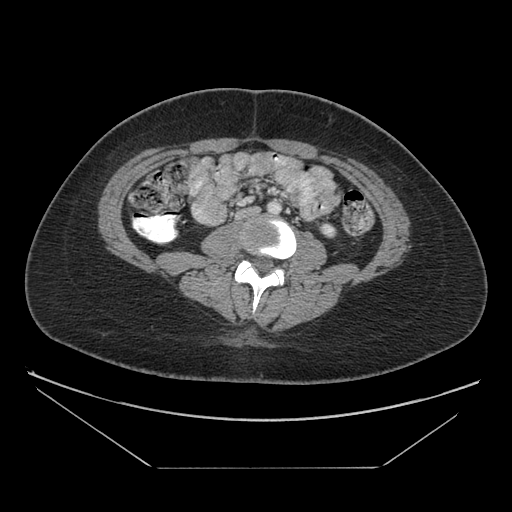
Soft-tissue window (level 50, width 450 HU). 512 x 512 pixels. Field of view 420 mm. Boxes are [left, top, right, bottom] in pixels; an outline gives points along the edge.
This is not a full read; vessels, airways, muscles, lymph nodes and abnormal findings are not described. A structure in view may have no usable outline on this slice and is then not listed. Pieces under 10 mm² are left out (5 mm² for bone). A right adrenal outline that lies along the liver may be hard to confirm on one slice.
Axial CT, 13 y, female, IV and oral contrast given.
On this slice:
[{"structure": "large bowel", "location": ["outline 189,156 197,156 199,159 187,175 183,203 184,222 181,232 167,244 144,239 132,227 128,194 150,172", "[342, 189, 375, 236]"]},
{"structure": "small bowel", "location": ["outline 262,151 297,158 303,162 305,171 315,165 329,169 340,195 336,206 314,220 304,221 274,178 253,176 243,179 225,203 224,222 218,225 196,222 186,199 188,176 194,166 205,156 211,156 217,166 222,154 246,152 253,155"]},
{"structure": "left kidney", "location": ["[321, 224, 335, 236]"]},
{"structure": "bone", "location": ["outline 243,261 248,262 260,278 269,275 277,269 280,269 283,272 283,283 268,286 261,293 255,309 253,307 254,290 251,284 248,282 238,282 235,279 235,272 237,267", "outline 273,221 284,222 293,232 296,242 296,248 295,251 286,258 274,257 261,252 262,248 275,247 280,243 280,234 278,228 272,223"]},
{"structure": "body surface (skin)", "location": ["outline 210,88 293,90 311,94 361,114 398,140 446,190 473,234 487,279 485,307 475,328 450,349 410,367 371,379 333,385 200,383 164,379 109,365 49,338 38,327 28,308 24,274 32,240 58,189 90,148 121,121 169,98"]}]